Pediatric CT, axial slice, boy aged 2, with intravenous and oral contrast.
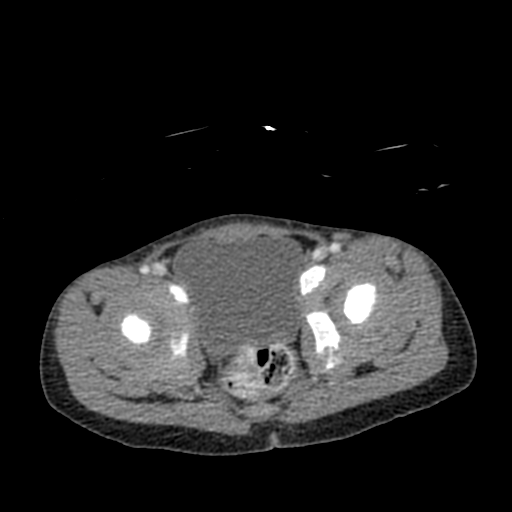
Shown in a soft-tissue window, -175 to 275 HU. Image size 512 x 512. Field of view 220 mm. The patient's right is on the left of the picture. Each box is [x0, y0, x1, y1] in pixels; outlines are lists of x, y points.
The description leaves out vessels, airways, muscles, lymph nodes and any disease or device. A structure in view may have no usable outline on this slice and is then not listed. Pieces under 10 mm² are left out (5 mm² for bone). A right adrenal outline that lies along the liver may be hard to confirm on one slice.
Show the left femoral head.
At [345, 284, 379, 321].
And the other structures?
- Right femoral head: [120, 314, 150, 343]
- Urinary bladder: outline 271,237 289,238 301,247 303,253 302,265 291,282 297,317 296,334 287,340 245,340 220,360 214,360 204,344 200,304 177,277 174,260 190,244 231,246
- Rectum: outline 247,343 279,343 292,351 295,357 295,370 289,384 282,392 261,400 243,400 233,397 222,388 219,379 222,362 238,347
- Other bones: [170, 285, 187, 302]; [172, 334, 187, 355]; [300, 266, 325, 294]; [307, 312, 339, 353]
- Skin surface: outline 236,213 374,232 397,238 422,251 449,281 469,322 476,353 475,368 469,382 441,402 350,437 236,455 200,455 125,445 78,425 54,408 45,395 40,378 40,349 48,316 64,289 88,270 168,233 207,218